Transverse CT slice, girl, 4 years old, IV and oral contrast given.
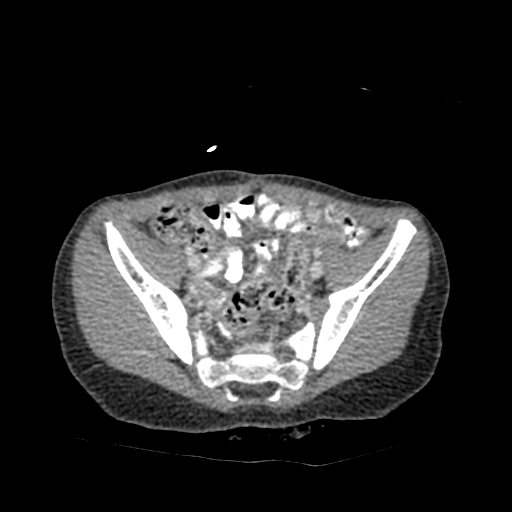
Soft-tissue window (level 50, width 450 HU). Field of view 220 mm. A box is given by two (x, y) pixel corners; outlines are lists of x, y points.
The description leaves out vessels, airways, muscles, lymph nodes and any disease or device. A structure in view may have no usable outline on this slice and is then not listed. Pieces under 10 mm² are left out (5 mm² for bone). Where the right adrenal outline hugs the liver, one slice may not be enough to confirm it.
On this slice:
Small intestine: outline (246, 193) (260, 193) (313, 208) (347, 213) (368, 230) (369, 240) (349, 248) (329, 235) (303, 234) (293, 238) (285, 246) (274, 275) (246, 278) (226, 291) (219, 304) (219, 315) (229, 339) (219, 331) (213, 331) (208, 338) (211, 357) (202, 357) (196, 353) (191, 328) (195, 301) (187, 281) (203, 259) (218, 246) (221, 234) (200, 204). The large intestine is at outline (174, 198) (202, 219) (217, 235) (217, 245) (209, 255) (199, 255) (190, 245) (163, 243) (148, 227) (147, 221) (150, 216) (162, 204); outline (295, 238) (304, 238) (309, 243) (309, 266) (305, 288) (300, 298) (285, 311) (274, 317) (264, 316) (251, 295) (240, 286) (259, 277) (275, 280) (279, 275) (286, 250) (290, 242). The rectum is at outline (234, 290) (240, 290) (245, 293) (256, 307) (259, 314) (259, 326) (257, 333) (254, 338) (248, 341) (235, 337) (223, 322) (221, 317) (222, 305) (228, 295). The bones are at outline (106, 222) (111, 222) (119, 232) (141, 266) (166, 291) (180, 300) (187, 316) (186, 329) (191, 342) (192, 356) (190, 364) (183, 361) (159, 334) (143, 304) (116, 267) (108, 246); outline (309, 322) (313, 324) (315, 334) (311, 356) (304, 362) (307, 371) (297, 389) (282, 385) (275, 380) (247, 382) (234, 379) (220, 382) (212, 387) (202, 381) (196, 365) (203, 358) (225, 363) (235, 355) (251, 353) (268, 354) (277, 361) (296, 360) (301, 362) (302, 360) (296, 356) (296, 351) (287, 340); (196, 335)-(206, 354); (227, 393)-(234, 400); outline (400, 219) (408, 220) (416, 232) (392, 270) (364, 300) (332, 358) (321, 368) (315, 368) (313, 362) (317, 340) (323, 318) (330, 307) (329, 296) (353, 285) (372, 268) (388, 246). Skin surface at outline (213, 170) (310, 178) (358, 194) (403, 202) (428, 220) (443, 247) (449, 287) (439, 358) (430, 378) (413, 396) (379, 417) (336, 421) (296, 437) (279, 438) (255, 429) (190, 433) (141, 427) (111, 416) (87, 394) (64, 359) (52, 312) (54, 267) (68, 232) (80, 214) (102, 198).